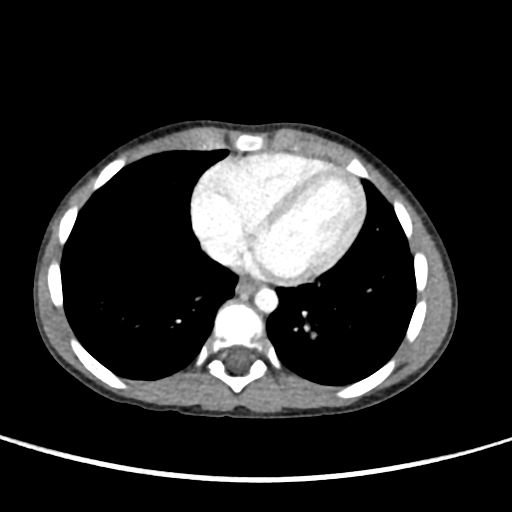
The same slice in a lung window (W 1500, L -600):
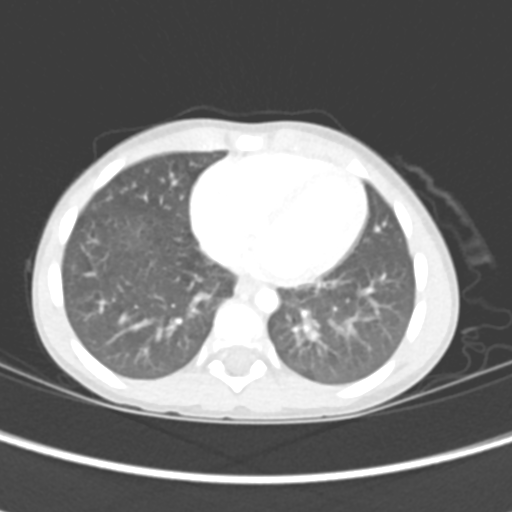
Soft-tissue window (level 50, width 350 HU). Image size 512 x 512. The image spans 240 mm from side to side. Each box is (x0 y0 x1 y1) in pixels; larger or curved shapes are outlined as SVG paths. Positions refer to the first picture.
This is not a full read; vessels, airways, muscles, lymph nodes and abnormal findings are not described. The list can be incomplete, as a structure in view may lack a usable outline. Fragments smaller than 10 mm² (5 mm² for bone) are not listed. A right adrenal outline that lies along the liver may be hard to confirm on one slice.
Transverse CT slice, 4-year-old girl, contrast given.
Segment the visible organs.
- Vertebral canal: (228 351 248 373)
- Right lung: outline M216 150L225 154L206 167L191 187L189 226L199 250L235 277L233 293L218 304L211 328L199 350L182 367L153 379L121 375L99 361L84 346L68 320L62 286V260L68 239L90 199L125 168L170 152Z with a hole M200 291L212 296L201 300L196 305L198 312L189 316V304Z with a hole M174 317H180L182 323L168 336L165 328Z
- Left lung: outline M367 183L390 206L405 237L413 263V308L401 340L382 365L354 381L322 383L301 375L280 358L268 334V319L280 307L279 289L298 290L313 286L317 291L328 284H336V279L325 281L323 278L348 255L362 233L368 217Z with a hole M301 308L308 309L320 325L321 344L311 342L301 333L303 340L297 345L291 328L301 322Z with a hole M354 315L358 316L352 323L356 332L349 336L329 324L330 319L342 324Z
- Heart: outline M260 152H284L328 162L350 172L361 184L365 215L359 229L340 258L309 279L296 283H272L241 275L211 257L194 231L191 199L202 175L229 158Z
- Esophagus: (237 279 263 294)
- Bone: (48 265 61 305); (59 208 76 242); outline M72 341H75L96 361L107 369L124 385V387L111 386L93 374L82 363L74 351L72 347Z; (94 160 123 187); outline M215 360L219 361L222 364L224 373L230 377L247 376L250 373L252 365L257 360L261 361L266 368L259 377L248 382L237 392L223 380L211 373L209 365Z; (214 305 261 350); (237 136 261 149); (268 348 278 366); outline M390 362H393V367L391 371L381 382L371 389L353 397H342L339 395V393L346 388L369 377Z; (347 159 367 176); (394 202 412 236); (407 301 425 340); (414 254 427 289)
- Body surface (skin): outline M191 120L243 124L294 122L326 128L365 147L406 185L445 246L457 292L456 318L450 339L439 358L419 379L395 395L352 413L297 421L245 422L197 419L109 399L79 381L53 357L36 322L34 273L40 245L55 210L91 168L121 145L155 128Z